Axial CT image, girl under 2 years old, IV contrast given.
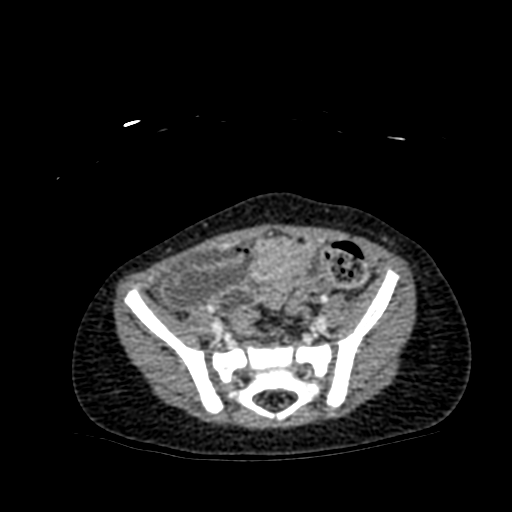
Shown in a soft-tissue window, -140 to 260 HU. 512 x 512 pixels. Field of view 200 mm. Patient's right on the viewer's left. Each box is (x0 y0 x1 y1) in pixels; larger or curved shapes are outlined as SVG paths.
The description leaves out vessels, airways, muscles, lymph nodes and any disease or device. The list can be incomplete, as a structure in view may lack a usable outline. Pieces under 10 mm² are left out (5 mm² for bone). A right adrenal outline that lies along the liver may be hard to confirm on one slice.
Anatomy:
Small intestine: outline M267 233L313 240L321 245L314 270L289 293L281 309L277 311L257 303L237 315L226 316L211 303L190 311H176L161 301L156 290L157 281L183 258Z
Large intestine: (230 310 269 337); outline M342 237L354 239L364 249L369 263L367 281L355 288L312 293L298 314L287 315L285 307L288 299L315 274L323 248L333 240Z
Bones: outline M133 292L136 293L141 302L144 303L184 345L203 352L208 379L222 404V408L218 412L212 413L206 409L187 366L177 352L143 323L125 302V299Z; outline M231 345L241 349L247 359L248 347L273 349L290 346L293 349L291 362L284 369L302 382L314 383L318 387L317 393L309 401L281 419L275 415L271 418L261 415L246 407L236 395L230 396V393L245 389L259 372L269 370L267 368L254 369L248 360L243 367L236 368L231 373L230 381L224 382L213 366L212 357L216 352H228Z with a hole M279 387L294 391L298 399L275 415L257 406L251 399L255 393L263 389Z; (295 344 331 377); outline M388 270H391L398 276L390 299L376 322L362 336L354 354L344 399L339 405L333 407L328 404L327 397L334 376L339 348L338 342L353 332L376 296Z
Skin surface: outline M271 191L295 192L321 201L360 208L412 238L431 255L461 306L471 339L470 377L454 410L436 425L396 443L338 455L267 462L202 460L182 451L125 439L93 423L74 394L71 355L80 320L105 278L128 259L197 220L250 196Z